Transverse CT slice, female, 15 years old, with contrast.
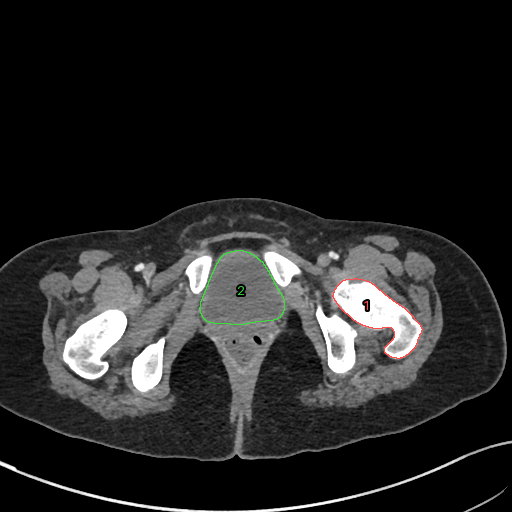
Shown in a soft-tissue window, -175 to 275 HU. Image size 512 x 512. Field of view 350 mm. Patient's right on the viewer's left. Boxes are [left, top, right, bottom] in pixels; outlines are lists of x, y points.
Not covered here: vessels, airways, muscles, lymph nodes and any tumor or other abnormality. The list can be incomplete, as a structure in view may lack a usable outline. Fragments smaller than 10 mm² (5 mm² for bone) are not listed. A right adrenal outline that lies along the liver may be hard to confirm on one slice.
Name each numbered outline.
1: left proximal femur
2: urinary bladder
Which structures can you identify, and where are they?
Urinary bladder at outline 235,250 253,254 269,271 284,299 284,310 277,319 230,324 213,323 202,317 200,301 214,267 223,254; about 22.3 cm² on this slice. Rectum at [219, 330, 269, 371]; about 6.5 cm² on this slice. Right proximal femur: outline 110,309 120,310 125,315 126,327 121,337 101,355 101,358 108,363 107,370 95,379 87,379 70,368 64,361 64,345 81,324; about 13.0 cm² on this slice. Left proximal femur at outline 354,278 374,284 404,307 420,324 421,333 415,347 408,354 400,358 386,354 384,347 393,338 393,330 390,327 372,328 362,325 353,320 336,303 332,296 336,286 342,280; about 16.5 cm² on this slice. Other bones at [131, 338, 164, 391]; [186, 256, 211, 293]; outline 270,251 287,258 294,263 299,270 298,273 294,274 291,277 289,283 285,286 280,285 274,279 266,263 264,255; outline 318,307 326,317 329,318 336,315 346,322 356,333 353,339 355,353 354,363 348,370 342,373 333,371 328,365 326,341 316,317. Outer skin contour: outline 228,198 274,200 335,220 410,226 454,243 481,270 501,313 508,351 498,380 484,393 405,431 278,459 237,456 222,461 202,461 140,455 63,435 0,406 1,264 46,240 102,230 132,230 186,206.